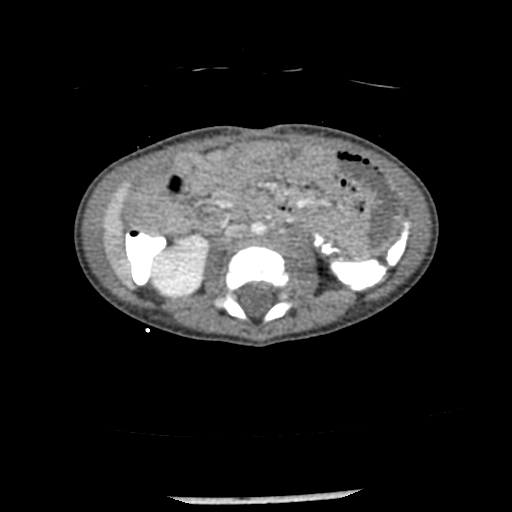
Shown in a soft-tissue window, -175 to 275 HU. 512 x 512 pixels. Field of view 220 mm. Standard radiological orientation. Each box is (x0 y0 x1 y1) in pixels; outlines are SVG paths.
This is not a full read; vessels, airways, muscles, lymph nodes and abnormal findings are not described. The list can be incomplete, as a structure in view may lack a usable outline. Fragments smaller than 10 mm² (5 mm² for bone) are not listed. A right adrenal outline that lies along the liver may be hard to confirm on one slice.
Pediatric CT, axial slice, boy under 2 years old, IV contrast given.
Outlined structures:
| Label | Position |
|---|---|
| Liver | outline M125 180L128 181L130 185L121 203V239L130 278L134 286L132 289L124 286L119 281L105 256L102 246V228L106 208L113 193Z |
| Small bowel | outline M256 138L277 139L297 145L311 142L328 144L359 153L375 162L390 178L405 209L388 247L375 256L354 257L322 231L313 229L305 232L297 225H281L266 219L229 223L217 236L188 232L174 238L146 223L127 225L124 222V198L133 181L146 168L183 150L204 153L233 142Z |
| Large bowel | (124 225 168 286); outline M405 215L409 219L411 231L403 255L392 273L378 286L366 292L354 291L344 286L314 251L308 238L312 232H319L330 238L351 258H377L395 240Z |
| Right kidney | outline M187 235H200L208 243L201 282L198 289L189 295L178 298L165 297L159 294L151 283L152 266L156 257L162 251L177 239Z |
| Bone | (218 295 245 318); (226 246 288 289); (265 302 289 320) |
| Body surface (skin) | outline M278 124H315L366 140L400 160L423 183L437 216V241L427 268L408 291L374 315L336 331L269 345H240L194 339L158 329L127 315L96 290L78 259L74 226L84 193L105 168L135 150L190 130L210 126L256 128Z |